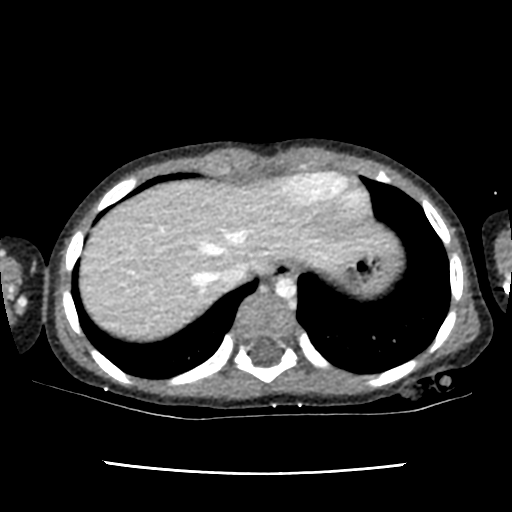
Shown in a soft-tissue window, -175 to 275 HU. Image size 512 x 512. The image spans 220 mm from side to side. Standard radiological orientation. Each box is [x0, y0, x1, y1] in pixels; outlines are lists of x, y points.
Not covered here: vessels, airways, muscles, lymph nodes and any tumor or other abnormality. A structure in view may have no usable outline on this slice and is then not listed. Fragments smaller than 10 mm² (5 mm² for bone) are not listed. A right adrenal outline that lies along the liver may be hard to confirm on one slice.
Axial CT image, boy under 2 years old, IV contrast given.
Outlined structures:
The vertebral canal is at [250, 338, 281, 366]. Right lung at outline 75,275 82,305 91,320 114,338 138,343 167,338 198,318 223,295 253,280 257,284 240,303 231,327 210,357 171,377 149,379 123,371 87,338 80,325 72,294; [134, 182, 153, 193]. The left lung is at outline 363,177 398,188 422,208 447,255 450,301 434,338 424,350 389,369 362,374 328,361 299,324 296,309 298,278 308,272 342,292 359,286 367,300 384,295 401,277 406,263 404,248 397,235 377,218. The heart is at outline 326,170 348,174 362,184 369,199 368,219 335,220 309,215 280,203 267,188 268,182 279,176. Esophagus at [265, 257, 301, 281]. Liver: outline 181,179 221,183 262,180 270,196 294,212 336,222 371,221 387,231 395,244 364,251 351,259 324,267 308,265 293,256 281,256 259,274 220,296 173,334 146,342 121,339 101,328 87,311 80,287 82,256 93,230 117,205 156,184. Stomach at outline 394,246 400,247 403,251 403,268 391,284 377,295 371,297 354,295 336,283 327,273 331,266 347,262 372,250. Bone: [63, 291, 79, 333]; [65, 232, 82, 270]; outline 94,350 118,368 130,382 122,382 104,371 92,356 92,351; [97, 179, 135, 210]; outline 226,335 228,335 232,340 232,348 225,363 217,371 211,375 192,382 182,384 171,383 171,380 174,378 192,370 213,356 222,344; outline 241,347 243,347 246,355 251,360 251,363 254,367 268,368 277,365 281,361 282,356 288,348 296,356 295,364 282,371 271,381 265,382 253,374 240,369 237,366 235,358; [300, 333, 327, 367]; [369, 361, 415, 386]; [376, 171, 389, 181]; [423, 200, 450, 243]; [430, 312, 455, 351]; [450, 254, 463, 299]. The body surface (skin) is at outline 298,138 354,144 398,162 426,182 469,230 478,230 499,216 510,219 510,297 496,308 489,339 474,359 456,371 425,375 398,387 385,399 363,405 283,406 231,411 154,405 109,393 77,379 44,345 24,343 15,335 1,307 4,303 0,280 1,236 19,238 41,247 49,245 84,199 105,178 129,162 149,154 222,140 268,143.